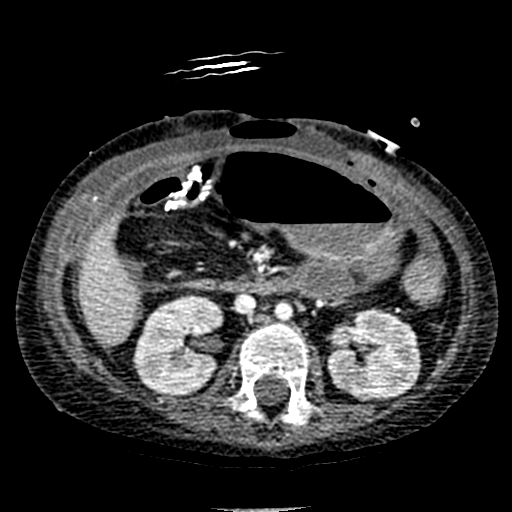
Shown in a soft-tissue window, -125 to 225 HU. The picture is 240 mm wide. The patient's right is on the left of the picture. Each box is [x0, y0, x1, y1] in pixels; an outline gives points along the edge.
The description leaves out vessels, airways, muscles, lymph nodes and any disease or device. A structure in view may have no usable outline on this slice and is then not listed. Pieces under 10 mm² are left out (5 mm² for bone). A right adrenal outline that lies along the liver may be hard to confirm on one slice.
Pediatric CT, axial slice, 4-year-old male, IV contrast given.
On this slice:
Spinal canal: [256, 379, 288, 405]. Liver at outline 113,212 119,214 114,232 114,248 139,292 141,306 130,334 117,345 105,347 93,338 86,325 80,307 78,282 86,245 102,219. Duodenum at [181, 277, 289, 294]. The small intestine is at [292, 257, 355, 300]; outline 392,242 397,244 400,252 400,265 398,270 393,275 375,285 365,290 361,290 358,287 358,284 364,273 367,261 382,246. Large intestine: outline 242,149 279,150 326,164 381,196 404,217 408,229 397,239 381,243 363,259 345,263 328,255 306,255 273,229 262,232 249,227 212,196 197,205 171,211 166,211 159,204 146,206 136,200 146,187 162,177 220,154; [401, 246, 445, 308]. Right kidney at outline 186,295 207,298 221,308 223,320 220,326 201,333 188,333 183,339 189,349 211,356 215,366 194,392 167,395 143,383 134,366 134,353 150,314 166,302. The left kidney is at outline 370,309 397,316 410,326 416,337 420,354 418,375 415,383 396,397 358,399 338,388 328,369 327,360 335,349 331,342 334,329 351,324 356,313. Skeleton: outline 275,324 282,324 292,330 306,349 303,397 310,407 309,415 303,423 292,423 284,419 288,413 292,391 288,380 277,372 265,372 253,383 255,410 260,415 259,418 250,415 248,410 235,409 225,403 226,397 236,394 242,386 242,345 251,334. Outer skin contour at outline 195,110 223,110 262,117 271,115 284,120 321,119 360,129 386,140 425,168 465,207 491,259 498,296 498,327 482,372 437,420 400,439 354,451 294,459 227,458 157,445 98,429 58,408 41,391 20,351 15,310 22,265 45,206 67,174 104,143 142,124.